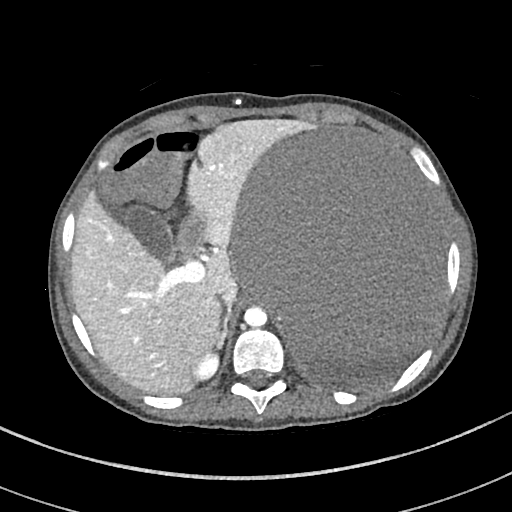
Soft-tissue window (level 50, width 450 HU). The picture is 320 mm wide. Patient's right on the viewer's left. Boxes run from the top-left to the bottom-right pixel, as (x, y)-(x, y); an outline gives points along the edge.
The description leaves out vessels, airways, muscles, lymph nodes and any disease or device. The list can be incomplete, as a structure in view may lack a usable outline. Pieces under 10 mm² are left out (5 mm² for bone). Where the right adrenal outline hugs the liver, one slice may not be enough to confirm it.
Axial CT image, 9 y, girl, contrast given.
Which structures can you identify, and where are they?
| Label | Position |
|---|---|
| Spinal canal | (250, 372)-(266, 388) |
| Liver | outline (260, 119) (296, 120) (317, 127) (293, 133) (269, 145) (239, 190) (227, 242) (229, 265) (237, 291) (217, 296) (219, 330) (212, 346) (198, 357) (193, 366) (192, 388) (181, 395) (161, 395) (138, 389) (123, 380) (102, 357) (86, 331) (76, 305) (72, 288) (72, 252) (83, 202) (94, 189) (100, 206) (162, 266) (172, 285) (200, 283) (205, 278) (209, 260) (220, 247) (207, 241) (208, 219) (188, 199) (187, 184) (192, 164) (201, 141) (217, 128) (233, 122) |
| Gallbladder | (125, 205)-(175, 264) |
| Stomach | outline (334, 127) (371, 131) (401, 150) (431, 187) (445, 233) (448, 300) (441, 325) (426, 349) (391, 384) (379, 389) (336, 390) (310, 383) (292, 360) (268, 310) (245, 296) (232, 264) (230, 246) (240, 196) (261, 157) (284, 139) |
| Duodenum | (177, 212)-(207, 262) |
| Large intestine | outline (174, 130) (200, 134) (197, 147) (185, 158) (183, 183) (174, 203) (168, 208) (154, 207) (141, 201) (132, 201) (120, 207) (103, 204) (98, 194) (98, 182) (108, 165) (141, 138) |
| Right adrenal gland | outline (230, 301) (231, 312) (226, 323) (227, 330) (224, 337) (223, 345) (218, 349) (218, 340) (220, 334) (223, 331) (224, 319) (227, 313) (227, 304) |
| Right kidney | (194, 353)-(219, 381) |
| Skeleton | (62, 214)-(74, 250); outline (74, 315) (79, 318) (85, 329) (91, 344) (93, 354) (88, 351) (75, 330) (72, 321) (72, 317); (144, 396)-(181, 408); outline (279, 380) (285, 384) (284, 390) (272, 396) (266, 402) (263, 410) (260, 413) (258, 413) (255, 406) (248, 398) (242, 395) (235, 394) (231, 390) (232, 386) (237, 383) (240, 383) (247, 386) (250, 389) (260, 392) (266, 390); (234, 329)-(282, 373); (334, 392)-(355, 404); outline (428, 350) (431, 353) (423, 369) (411, 381) (399, 389) (393, 391) (392, 389) (403, 373) (420, 356); outline (414, 149) (420, 150) (429, 159) (437, 174) (437, 183) (431, 180) (421, 170) (412, 153); (447, 244)-(459, 291) |
| Outer skin contour | outline (211, 92) (267, 96) (327, 94) (351, 98) (398, 117) (432, 150) (473, 228) (477, 274) (471, 312) (459, 348) (444, 371) (420, 394) (350, 421) (263, 433) (229, 433) (167, 427) (142, 421) (97, 396) (75, 373) (56, 335) (48, 295) (48, 253) (58, 208) (89, 154) (114, 127) (152, 106) |